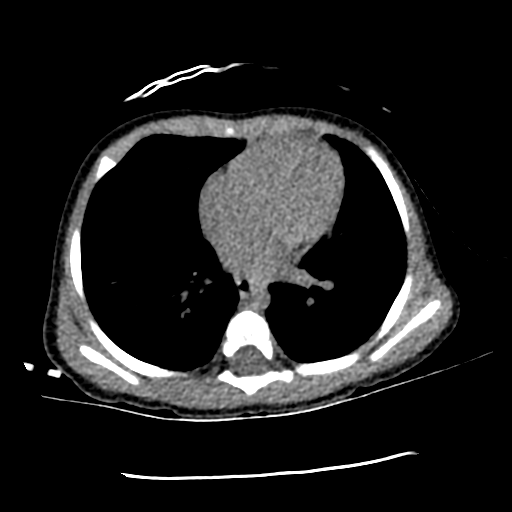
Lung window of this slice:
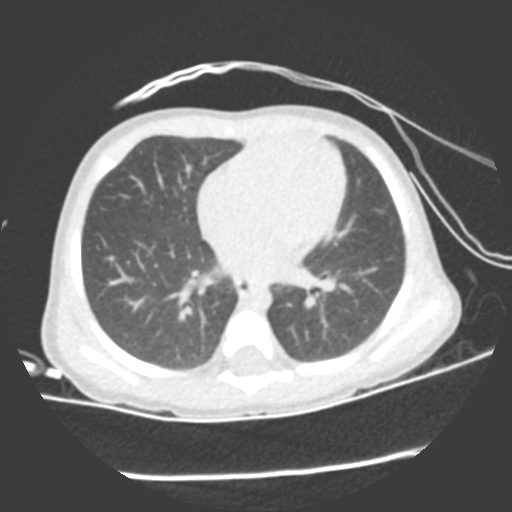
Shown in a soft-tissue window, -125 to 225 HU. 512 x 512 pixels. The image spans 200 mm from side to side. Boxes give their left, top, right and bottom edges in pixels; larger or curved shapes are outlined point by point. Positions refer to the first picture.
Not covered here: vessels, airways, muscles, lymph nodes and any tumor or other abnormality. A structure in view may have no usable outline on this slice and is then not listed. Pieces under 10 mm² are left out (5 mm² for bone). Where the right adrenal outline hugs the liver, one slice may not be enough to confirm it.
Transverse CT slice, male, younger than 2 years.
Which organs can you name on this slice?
Right lung, heart, vertebral canal, esophagus and left lung.
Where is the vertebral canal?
At left=233, top=347, right=264, bottom=375.
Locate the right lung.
Outline (161, 134) (236, 140) (243, 146) (206, 177) (197, 194) (197, 222) (201, 237) (211, 247) (217, 264) (211, 272) (199, 276) (195, 269) (183, 288) (170, 296) (178, 296) (181, 306) (193, 287) (196, 286) (197, 293) (202, 294) (215, 281) (214, 274) (228, 276) (237, 293) (235, 308) (212, 355) (204, 363) (189, 369) (171, 369) (139, 359) (115, 343) (90, 308) (82, 276) (82, 227) (96, 185) (141, 140).
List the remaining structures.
Heart: outline (288, 134) (316, 136) (336, 152) (343, 172) (343, 190) (336, 215) (326, 231) (287, 273) (228, 270) (220, 263) (200, 224) (202, 189) (219, 168) (250, 147)
Esophagus: left=236, top=274, right=266, bottom=299
Left lung: outline (335, 139) (352, 144) (381, 175) (405, 238) (405, 270) (385, 316) (364, 341) (336, 357) (298, 361) (278, 342) (266, 316) (272, 303) (270, 286) (288, 284) (322, 292) (331, 292) (336, 287) (333, 277) (321, 279) (302, 264) (304, 257) (321, 240) (327, 242) (334, 236) (339, 238) (347, 231) (336, 231) (346, 192) (346, 171) (342, 156) (333, 143)
Bone: left=69, top=231, right=81, bottom=294; outline (83, 345) (98, 352) (124, 371) (134, 376) (137, 380) (137, 383) (133, 384) (114, 371) (87, 358) (80, 351) (80, 347); outline (91, 322) (96, 325) (117, 347) (130, 356) (142, 362) (172, 373) (166, 376) (149, 376) (130, 369) (116, 359) (105, 348) (92, 329); left=97, top=156, right=115, bottom=177; outline (225, 371) (230, 372) (233, 376) (237, 378) (261, 376) (268, 372) (281, 373) (284, 371) (290, 371) (292, 373) (292, 378) (289, 381) (285, 381) (282, 379) (271, 381) (264, 386) (258, 388) (253, 393) (247, 394) (241, 388) (219, 379) (218, 377); left=224, top=311, right=272, bottom=358; outline (353, 354) (357, 355) (357, 358) (354, 362) (344, 368) (335, 371) (323, 374) (304, 375) (297, 370) (302, 365) (334, 360); outline (369, 150) (373, 150) (384, 162) (399, 188) (407, 214) (407, 229) (404, 226) (388, 184) (382, 172) (369, 153); outline (435, 300) (439, 301) (439, 306) (430, 317) (412, 328) (381, 357) (376, 360) (373, 360) (371, 358) (373, 353) (401, 331) (411, 319) (424, 307); outline (408, 277) (410, 277) (411, 279) (411, 284) (408, 296) (401, 312) (391, 327) (383, 335) (379, 337) (378, 336) (382, 329) (384, 321)
Body surface (skin): outline (278, 106) (315, 108) (342, 116) (368, 130) (393, 155) (417, 195) (435, 252) (455, 293) (457, 317) (451, 332) (410, 371) (334, 405) (303, 413) (194, 421) (160, 411) (110, 405) (85, 395) (51, 365) (44, 345) (44, 316) (60, 224) (74, 181) (86, 157) (116, 128) (154, 112) (209, 110) (230, 113)